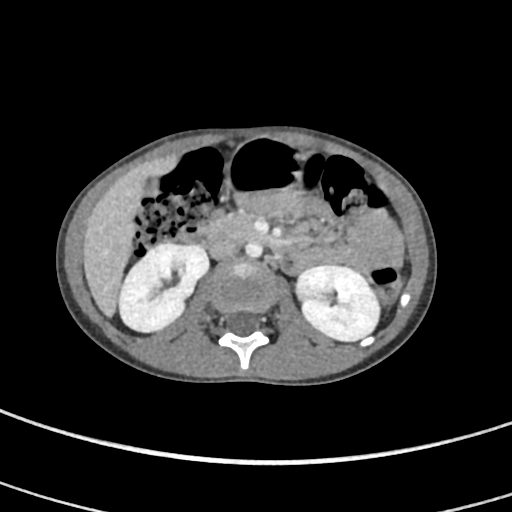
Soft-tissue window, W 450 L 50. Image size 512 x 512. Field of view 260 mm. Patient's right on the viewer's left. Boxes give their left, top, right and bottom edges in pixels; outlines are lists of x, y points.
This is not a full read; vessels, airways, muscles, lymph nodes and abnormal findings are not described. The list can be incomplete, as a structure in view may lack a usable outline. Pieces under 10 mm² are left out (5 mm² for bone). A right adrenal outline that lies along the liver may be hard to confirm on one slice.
Pediatric CT, axial slice, girl, 5 years old, with contrast.
Outlined structures:
Liver: outline (168, 154) (175, 156) (175, 165) (161, 174) (149, 173) (141, 182) (139, 198) (130, 221) (131, 246) (121, 272) (114, 310) (108, 317) (92, 295) (84, 262) (83, 245) (90, 213) (97, 199) (121, 176) (140, 164)
Right kidney: outline (165, 243) (203, 249) (208, 259) (208, 268) (194, 284) (185, 300) (184, 310) (176, 319) (155, 331) (137, 331) (129, 327) (120, 316) (122, 285) (139, 260) (150, 250)
Large intestine: outline (206, 145) (217, 148) (224, 159) (225, 175) (219, 200) (225, 214) (213, 222) (200, 225) (196, 231) (181, 233) (178, 241) (158, 243) (133, 260) (132, 220) (142, 197) (157, 190) (160, 178) (178, 164) (178, 157) (183, 152); outline (314, 152) (345, 154) (352, 158) (385, 192) (388, 198) (387, 205) (367, 211) (353, 221) (337, 219) (316, 190) (305, 191) (301, 186) (305, 161); left=370, top=267, right=401, bottom=307
Gallbladder: left=143, top=175, right=158, bottom=193
Duodenum: outline (207, 225) (221, 228) (225, 231) (228, 238) (214, 242) (206, 248) (198, 244) (186, 243) (182, 239) (182, 234) (193, 234) (197, 232) (199, 228); left=271, top=245, right=305, bottom=275
Pancreas: left=218, top=217, right=255, bottom=242
Spinal canal: left=227, top=311, right=257, bottom=336
Stomach: outline (259, 137) (276, 138) (292, 146) (301, 158) (301, 174) (295, 182) (285, 187) (259, 192) (237, 192) (233, 189) (230, 180) (230, 162) (242, 145)
Small intestine: outline (295, 187) (304, 193) (317, 193) (339, 222) (350, 224) (371, 212) (387, 210) (403, 236) (401, 265) (379, 265) (366, 273) (337, 263) (309, 266) (297, 244) (341, 240) (348, 234) (344, 226) (335, 227) (320, 217) (319, 231) (293, 235) (290, 230) (298, 220) (296, 215) (259, 215) (242, 208) (233, 197) (234, 194) (267, 193)
Left kidney: outline (324, 265) (343, 266) (357, 272) (377, 298) (379, 317) (374, 329) (365, 337) (354, 341) (335, 339) (315, 328) (306, 319) (295, 286) (305, 270)
Skeleton: outline (256, 331) (261, 332) (268, 339) (268, 341) (267, 343) (257, 346) (251, 352) (248, 366) (244, 369) (241, 367) (238, 354) (232, 348) (220, 345) (219, 340) (228, 332) (239, 337) (247, 337); left=361, top=337, right=373, bottom=345
Outer skin contour: outline (274, 126) (305, 127) (345, 140) (385, 161) (414, 189) (431, 224) (437, 261) (431, 301) (414, 332) (399, 348) (375, 365) (340, 380) (314, 385) (173, 380) (136, 369) (100, 347) (69, 312) (56, 272) (58, 234) (77, 195) (113, 163) (163, 136) (201, 128)